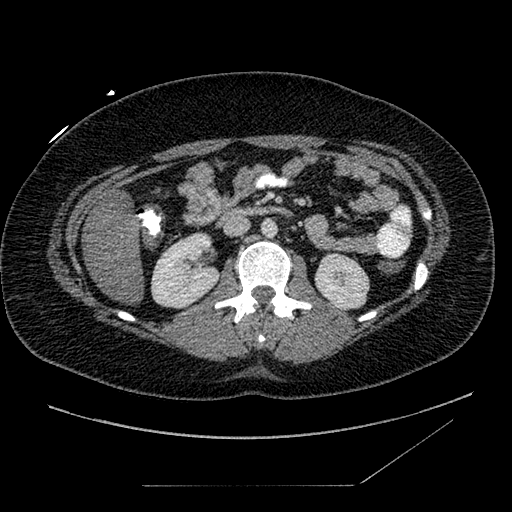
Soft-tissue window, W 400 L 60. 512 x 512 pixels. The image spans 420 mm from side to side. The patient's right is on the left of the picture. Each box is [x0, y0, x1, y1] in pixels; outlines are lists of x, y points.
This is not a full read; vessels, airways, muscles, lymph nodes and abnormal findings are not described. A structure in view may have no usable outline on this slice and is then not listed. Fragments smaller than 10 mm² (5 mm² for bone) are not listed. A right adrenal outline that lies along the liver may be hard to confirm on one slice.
CT, axial slice, 16-year-old male, IV and oral contrast given.
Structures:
Spinal canal at [251, 285, 273, 302]. The liver is at outline 115,188 129,193 137,220 138,254 143,278 143,295 137,305 119,303 106,296 90,277 82,253 82,228 93,202 103,192. Duodenum: outline 274,206 286,208 290,210 292,214 282,215 278,213 267,213 261,215 253,215 241,213 230,216 220,227 216,226 216,224 222,217 235,208. The small intestine is at outline 310,153 365,162 404,197 411,212 413,231 410,244 400,257 322,250 310,240 304,226 304,220 310,214 323,214 336,231 342,232 373,233 385,220 381,212 369,215 353,212 348,200 356,194 369,192 369,187 359,180 340,175 333,166 324,163 306,166 288,189 268,188 251,194 208,224 193,225 183,219 187,199 178,186 192,165 223,160 226,167 216,173 215,179 223,192 230,193 234,177 242,167 261,164 279,172 291,158. Large intestine: [136, 185, 167, 248]; [376, 259, 407, 275]. Right kidney: outline 195,232 203,232 212,239 213,249 210,261 218,271 218,279 203,295 185,307 170,308 159,305 151,293 152,275 156,263 172,244. Left kidney at [314, 252, 369, 310]. Bones: [120, 312, 131, 319]; outline 258,242 270,242 283,250 290,262 284,293 298,302 309,304 309,308 295,308 290,316 277,315 272,302 276,292 270,285 266,284 256,285 251,290 251,295 255,301 253,310 244,314 237,321 235,319 236,310 233,306 216,306 218,302 233,298 241,293 242,283 237,265 241,253; [362, 312, 374, 319]; [414, 265, 427, 288]. The skin surface is at outline 256,70 314,76 389,102 430,126 463,157 485,195 495,246 493,288 475,331 447,358 412,375 366,391 304,401 261,395 242,395 208,403 155,399 112,389 41,361 24,346 10,324 1,292 0,272 2,228 19,189 39,160 63,133 113,97 181,78.